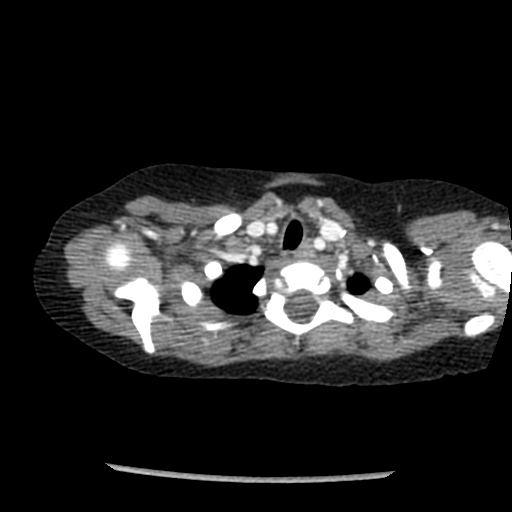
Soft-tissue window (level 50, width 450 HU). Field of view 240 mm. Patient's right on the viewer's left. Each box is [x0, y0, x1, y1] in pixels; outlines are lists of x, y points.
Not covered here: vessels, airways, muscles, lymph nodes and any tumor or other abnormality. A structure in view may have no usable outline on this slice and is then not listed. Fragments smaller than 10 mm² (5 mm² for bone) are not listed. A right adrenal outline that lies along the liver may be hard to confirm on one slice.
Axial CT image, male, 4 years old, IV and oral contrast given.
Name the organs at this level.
Right lung, vertebral canal, esophagus and left lung.
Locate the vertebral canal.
At [286, 292, 316, 323].
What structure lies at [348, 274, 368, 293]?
Left lung.
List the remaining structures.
Right lung: [212, 266, 260, 313]
Esophagus: [296, 237, 316, 257]
Bone: [106, 244, 130, 269]; outline 140,277 144,278 155,287 158,294 157,298 159,302 159,313 153,316 150,322 150,337 154,348 151,352 145,349 142,338 132,320 132,311 135,303 131,299 118,297 115,294 119,287; [181, 282, 201, 306]; [203, 323, 223, 330]; [204, 261, 221, 279]; [214, 213, 241, 236]; [253, 279, 265, 295]; outline 274,292 284,297 285,300 283,304 283,311 294,323 309,323 318,310 321,300 328,300 349,312 353,320 350,323 347,323 330,319 300,334 288,331 276,325 266,317 265,310; [275, 279, 281, 287]; [280, 262, 330, 294]; outline 344,293 376,305 384,306 392,312 392,315 383,322 367,320 360,317 342,299 342,295; [375, 276, 392, 294]; outline 385,244 390,244 396,248 403,258 407,276 407,284 409,287 403,287 392,271 384,255; [428, 261, 441, 288]; [465, 315, 493, 335]; [470, 273, 494, 297]; [472, 242, 511, 291]
Body surface (skin): outline 166,163 328,172 371,181 431,179 463,186 498,203 510,213 510,304 489,357 474,371 430,381 381,386 326,386 149,375 125,367 86,345 58,325 40,303 33,280 36,258 56,222 71,207 137,170